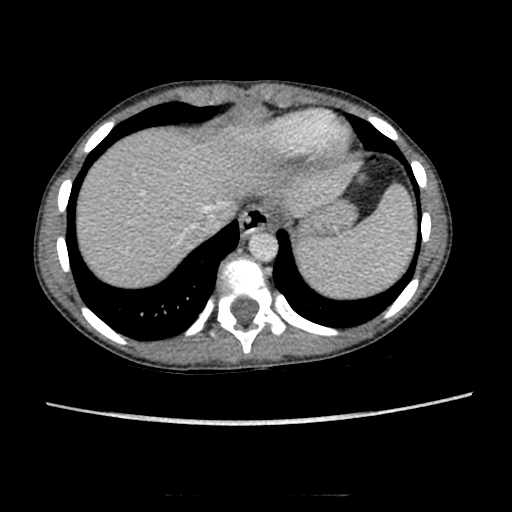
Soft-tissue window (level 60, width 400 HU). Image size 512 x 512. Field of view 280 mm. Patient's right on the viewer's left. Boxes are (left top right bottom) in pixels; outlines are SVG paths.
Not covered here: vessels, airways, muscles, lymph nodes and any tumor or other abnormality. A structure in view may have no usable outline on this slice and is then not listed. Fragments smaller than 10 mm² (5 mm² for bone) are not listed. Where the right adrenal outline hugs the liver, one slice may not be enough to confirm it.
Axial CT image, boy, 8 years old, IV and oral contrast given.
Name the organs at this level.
Spinal canal, right lung, left lung, heart, esophagus, liver, spleen and stomach.
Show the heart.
Outline M308 108H326L344 117L351 128V137L346 149L322 156L292 157L272 150L258 136L256 130L270 120Z.
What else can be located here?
Spinal canal: (231 299 259 323)
Right lung: outline M174 102L196 108L212 106L215 112L200 121L150 125L122 135L91 162L75 196L73 231L81 261L98 282L117 290H147L165 282L197 248L228 225L233 227V248L219 260L213 288L195 318L173 335L137 339L111 327L82 298L66 243L68 201L86 159L113 129L149 108Z
Left lung: outline M279 231H283L287 236L293 264L301 280L310 290L326 300L335 302L366 300L389 290L410 270L411 276L397 296L369 319L355 325L344 326L317 323L296 311L276 286L274 263L280 249L277 237Z; outline M350 115L355 116L369 123L379 133L388 138L397 147L401 153L403 160H400L391 153L386 151L366 148L348 118Z
Esophagus: (239 206 268 232)
Liver: outline M237 123L248 126L257 144L281 160L362 157L363 163L348 186L322 201H281L250 189L240 199L226 225L196 245L167 275L152 285L121 288L99 278L78 247L76 206L84 178L100 156L116 142L146 128L171 126L224 130Z
Spleen: outline M391 183L404 187L416 215V241L403 275L389 287L356 299H333L314 289L298 269L292 252V237L324 238L345 234L370 215Z
Stomach: (271 199 359 236)
Bones: (56 237 68 271); (57 180 71 210); outline M84 308L88 309L122 338L124 343H118L98 331L85 318L82 312Z; outline M108 122H111L112 126L107 134L94 147L86 151L84 148L90 137L101 126Z; outline M209 301H211L213 306L208 316L203 322L202 327L195 333H188V330L200 317Z; outline M240 259L248 260L256 265L263 279V285H260L258 288L264 287L267 289L271 297L269 308L285 327L279 334H276L272 331L273 324L265 321L251 342L247 353L244 352L241 342L223 327L218 320L219 301L233 294L234 297L229 306V310L235 318L233 328L242 332H248L259 327L254 321L259 310L258 302L246 293H235L234 284L229 281L231 272L228 270V267Z; outline M279 295H281L285 299L291 309L299 316L312 323L329 328L333 330L334 333L330 335L314 334L289 323L281 316L275 305L276 298Z; (369 117 397 139); outline M413 280L417 281V287L412 296L406 304L394 314L386 317V313L404 289Z; (411 161 426 187); (421 213 430 241)
Skin surface: outline M211 79L284 80L347 92L386 115L430 160L449 205L452 229L449 255L428 296L386 335L360 349L322 361L252 371L170 373L142 367L104 349L73 326L48 299L34 266V232L42 196L63 159L95 122L127 98L163 84Z